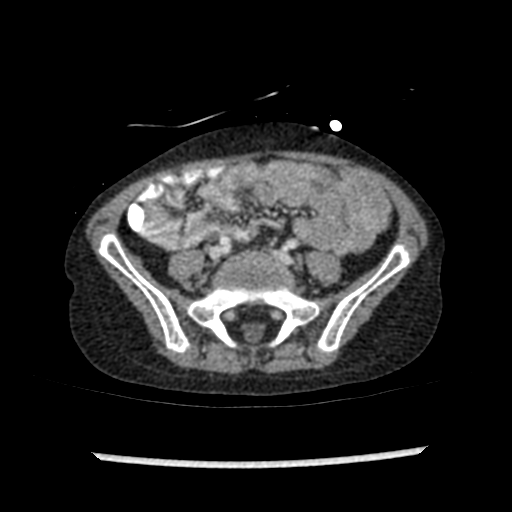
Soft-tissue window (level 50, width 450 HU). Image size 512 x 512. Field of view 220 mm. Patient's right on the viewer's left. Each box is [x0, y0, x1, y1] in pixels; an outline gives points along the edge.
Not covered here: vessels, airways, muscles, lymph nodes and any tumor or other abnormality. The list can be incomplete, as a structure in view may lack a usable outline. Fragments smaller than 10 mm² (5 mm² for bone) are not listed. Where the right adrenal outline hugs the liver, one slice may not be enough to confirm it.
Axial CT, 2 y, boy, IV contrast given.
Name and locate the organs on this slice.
| Structure | Location |
|---|---|
| Small intestine | outline 271,157 318,164 336,172 340,164 346,164 368,173 383,185 389,196 394,213 391,224 383,234 375,237 369,249 357,254 348,251 343,257 338,257 331,249 324,252 313,245 303,244 293,233 290,218 314,218 317,213 312,207 292,207 280,200 276,200 272,207 265,207 254,191 247,187 239,192 243,200 240,213 226,213 213,207 204,221 236,224 242,229 250,223 259,230 249,241 239,241 229,233 223,234 215,226 203,235 197,245 167,251 138,233 143,227 145,212 142,203 134,199 156,178 200,164 214,165 232,159 264,164 |
| Large intestine | [127, 203, 143, 231]; [254, 216, 286, 230] |
| Skeleton | outline 107,234 112,234 116,238 125,257 133,268 146,281 160,291 169,302 179,327 188,343 187,347 182,352 167,346 160,319 150,300 141,288 99,252 101,241; outline 284,288 303,300 314,302 318,307 318,312 306,322 297,325 286,337 274,345 271,344 278,336 287,314 283,309 266,302 261,297 247,299 220,312 219,319 234,344 233,346 224,342 211,328 198,322 188,312 192,303 204,299 217,289 230,291 242,289 257,293; outline 398,244 402,245 407,251 409,258 408,263 389,276 378,291 372,291 358,303 349,316 335,349 325,351 320,348 318,342 338,304 346,296 361,287 366,282 369,275 385,262 394,246 |
| Outer skin contour | outline 258,121 294,122 335,130 395,170 429,205 441,227 444,251 441,312 428,344 408,364 383,377 278,397 178,393 127,383 103,373 78,347 69,321 65,257 78,220 109,186 182,140 213,128 |